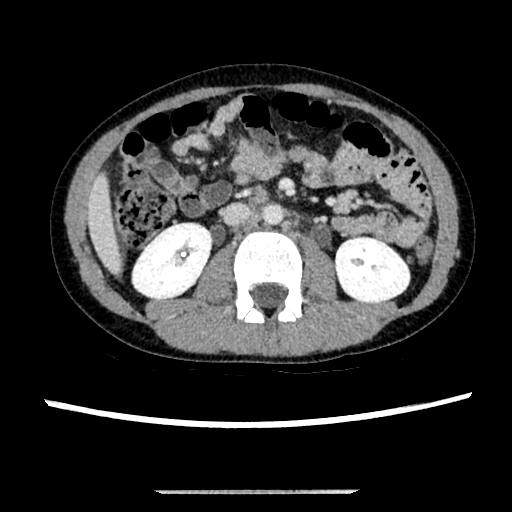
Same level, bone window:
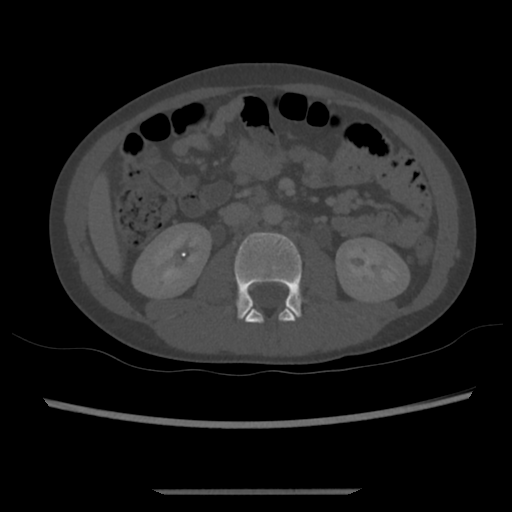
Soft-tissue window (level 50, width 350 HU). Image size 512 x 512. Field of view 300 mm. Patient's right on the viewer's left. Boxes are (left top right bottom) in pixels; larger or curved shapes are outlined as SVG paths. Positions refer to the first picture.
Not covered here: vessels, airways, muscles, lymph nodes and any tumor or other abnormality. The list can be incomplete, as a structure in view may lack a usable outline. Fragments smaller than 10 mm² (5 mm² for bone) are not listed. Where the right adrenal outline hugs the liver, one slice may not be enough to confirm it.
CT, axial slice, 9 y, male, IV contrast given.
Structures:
[{"structure": "liver", "location": ["outline M100 171H103L108 179L113 225L122 270V275L118 278L99 259L90 239L88 229L87 206L89 193L92 183Z"]},
{"structure": "large intestine", "location": ["outline M138 182L157 183L175 202L176 213L143 247L131 251L124 246L117 233L114 221V201L120 189Z", "(271 90 343 129)", "(414 234 433 266)"]},
{"structure": "small intestine", "location": ["outline M241 92H255L265 99L273 126L287 152L294 145H304L331 161L340 140V131L347 123L361 119L376 125L397 149L405 147L423 172L432 200L427 232H421L408 248L393 245L374 235H341L335 232L329 221L332 216L354 217L385 209L402 220L409 209L390 197L375 181L307 187L298 179L302 172L301 162L287 161L282 170L270 179L260 181L252 178L233 187L225 203L198 217L185 216L174 195L154 179L123 183L122 156L118 147L123 137L138 123L158 112L196 100L215 110Z"]},
{"structure": "right kidney", "location": ["outline M185 222L203 226L211 236L209 255L199 276L190 287L173 297L159 299L140 293L133 286L131 279L137 258L159 233L172 225Z"]},
{"structure": "left kidney", "location": ["outline M364 236L375 238L388 245L408 266L409 283L398 295L378 302H365L350 296L340 284L335 268L336 252L344 241Z"]},
{"structure": "skeleton", "location": ["outline M254 232L284 235L296 247L301 260L302 301L301 315L294 321H281L278 318L286 306L285 299L289 290L284 284L276 281L253 283L247 291L253 301L252 307L263 317L261 323L246 322L237 316L238 287L234 262L241 243Z"]},
{"structure": "outer skin contour", "location": ["outline M243 63L304 66L361 84L413 114L450 152L471 197L475 245L471 267L461 290L427 326L387 347L323 363H197L153 355L123 343L96 324L70 297L52 255L50 211L56 183L72 153L100 123L149 91L208 68Z"]}]